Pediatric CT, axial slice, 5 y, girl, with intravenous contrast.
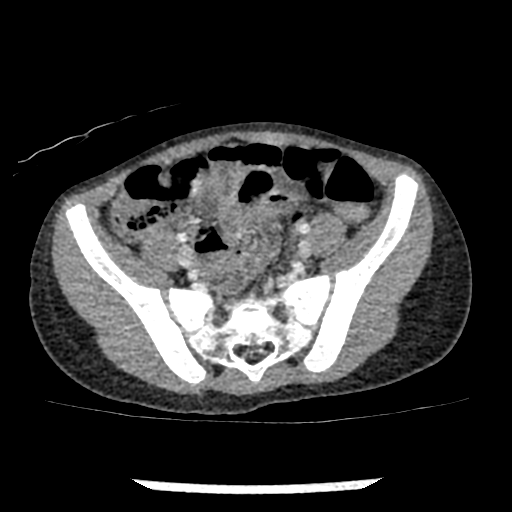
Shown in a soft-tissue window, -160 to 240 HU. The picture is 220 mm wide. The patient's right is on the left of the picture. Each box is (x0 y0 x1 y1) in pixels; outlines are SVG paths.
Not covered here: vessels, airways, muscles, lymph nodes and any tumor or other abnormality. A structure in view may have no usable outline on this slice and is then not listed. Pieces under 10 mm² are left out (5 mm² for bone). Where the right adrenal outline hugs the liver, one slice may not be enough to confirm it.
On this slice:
Large intestine: outline M182 157L192 158L197 162L198 181L194 195L183 207L179 217L170 225L140 239L126 240L116 234L108 221V210L125 176L137 166L165 164Z; outline M291 145L307 149L337 148L355 159L366 170L373 183L374 197L369 204L371 215L361 222L347 221L293 182L284 172L282 163L284 150Z; (287 210 305 251)
Small intestine: outline M237 142L278 145L282 150L280 165L284 175L311 196L315 205L292 211L283 222L282 244L265 269L246 287L223 295L209 289L199 276L192 238L202 220L183 210L199 190L200 164L194 156L209 147Z with a hole M246 227H255L259 232V246L254 251L244 250L234 241V233Z
Bones: outline M77 204L84 206L89 224L100 245L119 269L138 285L160 291L170 318L180 329L191 355L205 372L203 379L196 383L189 382L169 367L133 308L87 261L66 216V211Z; outline M324 275L329 278L330 287L322 310L314 324H301L310 331L309 339L287 357L269 365L257 381L236 367L213 360L203 350L201 353L197 351L189 339L198 331L186 330L169 306L171 288L200 291L210 298L212 305L204 314L203 324L220 329L229 321L228 309L274 299L275 303L265 305L266 311L279 326L287 325L290 318L294 322L298 320L291 311L294 307L287 305L282 298L284 292L296 281Z with a hole M265 340H270L276 347L252 366L231 351L235 343Z; outline M403 174L417 184L407 226L363 289L336 358L325 369L312 371L307 368L304 360L318 336L334 292L335 275L359 263L376 243L390 214L396 179Z
Skin surface: outline M239 123H284L310 128L342 140L403 155L428 173L457 220L471 269L468 314L459 337L444 356L417 373L373 389L283 403L237 415L171 413L113 401L86 389L56 365L36 333L30 312L32 254L52 205L74 185L131 162L172 138Z